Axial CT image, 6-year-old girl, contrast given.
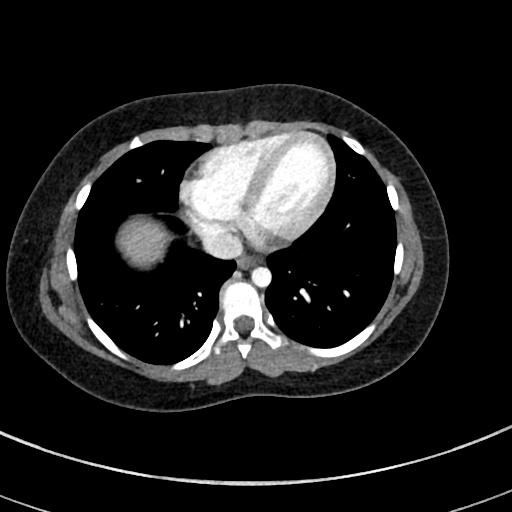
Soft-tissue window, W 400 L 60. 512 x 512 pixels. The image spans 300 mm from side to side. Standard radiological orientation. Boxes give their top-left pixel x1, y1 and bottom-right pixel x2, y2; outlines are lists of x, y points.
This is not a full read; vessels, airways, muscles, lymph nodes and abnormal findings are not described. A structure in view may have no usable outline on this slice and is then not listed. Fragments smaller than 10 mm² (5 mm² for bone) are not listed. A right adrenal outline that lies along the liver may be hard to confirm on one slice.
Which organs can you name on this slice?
Spinal canal, right lung, left lung, heart, esophagus and liver.
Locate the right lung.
Outline [160, 140, 197, 142, 207, 145, 207, 148, 184, 169, 177, 184, 177, 200, 173, 209, 133, 211, 117, 222, 111, 234, 113, 254, 134, 276, 148, 276, 161, 268, 173, 248, 181, 244, 216, 260, 235, 263, 235, 268, 217, 290, 217, 310, 205, 340, 192, 353, 172, 363, 151, 363, 129, 353, 94, 320, 80, 290, 74, 251, 78, 217, 96, 181, 131, 150] with a hole [180, 311, 191, 320, 190, 325, 181, 330, 177, 324].
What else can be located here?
Spinal canal: outline [239, 315, 249, 315, 253, 318, 254, 326, 253, 329, 248, 333, 239, 333, 233, 327, 233, 320, 235, 317]
Left lung: outline [330, 136, 362, 156, 385, 187, 395, 222, 395, 253, 391, 284, 373, 318, 346, 341, 331, 347, 316, 347, 286, 334, 268, 308, 266, 291, 273, 277, 268, 257, 281, 250, 296, 249, 296, 241, 326, 211, 336, 188, 337, 166] with a hole [300, 287, 310, 294, 312, 302, 309, 305, 297, 293]
Heart: outline [297, 130, 310, 131, 322, 137, 334, 157, 333, 190, 322, 212, 309, 227, 282, 247, 247, 250, 232, 258, 208, 253, 191, 228, 179, 198, 180, 183, 188, 168, 214, 148]
Esophagus: outline [246, 254, 262, 256, 263, 263, 249, 270, 240, 269, 237, 265, 237, 260, 239, 257]
Liver: outline [136, 214, 147, 214, 155, 218, 166, 227, 170, 236, 163, 257, 156, 263, 143, 268, 138, 268, 130, 264, 122, 256, 115, 242, 116, 234, 121, 225]
Bones: x1=66 y1=250 x2=76 y2=279; x1=76 y1=185 x2=89 y2=208; outline [89, 319, 112, 341, 124, 357, 121, 357, 111, 351, 98, 339, 89, 326]; x1=130 y1=137 x2=141 y2=147; outline [215, 320, 219, 325, 219, 331, 211, 345, 209, 353, 203, 359, 193, 365, 182, 369, 174, 368, 176, 364, 188, 358, 204, 344, 212, 331, 213, 323]; outline [240, 283, 251, 286, 257, 294, 261, 308, 261, 322, 271, 333, 279, 337, 280, 344, 277, 347, 273, 348, 263, 339, 253, 337, 251, 332, 255, 326, 254, 319, 243, 313, 235, 317, 232, 321, 233, 329, 238, 337, 233, 340, 222, 341, 222, 337, 226, 330, 224, 322, 224, 295, 230, 285]; x1=238 y1=344 x2=250 y2=357; x1=267 y1=315 x2=273 y2=324; outline [371, 326, 373, 326, 373, 329, 370, 334, 359, 345, 344, 354, 338, 356, 323, 357, 316, 355, 310, 350, 335, 348, 348, 342]; x1=344 y1=137 x2=363 y2=153; x1=387 y1=185 x2=398 y2=209; x1=394 y1=244 x2=403 y2=273
Skin surface: outline [270, 83, 319, 88, 352, 102, 388, 127, 420, 164, 439, 202, 449, 246, 445, 294, 427, 336, 418, 349, 390, 374, 364, 387, 334, 395, 260, 395, 200, 409, 152, 412, 115, 405, 77, 387, 24, 341, 12, 320, 6, 297, 5, 274, 10, 242, 24, 205, 39, 178, 72, 136, 93, 119, 118, 106, 162, 94]